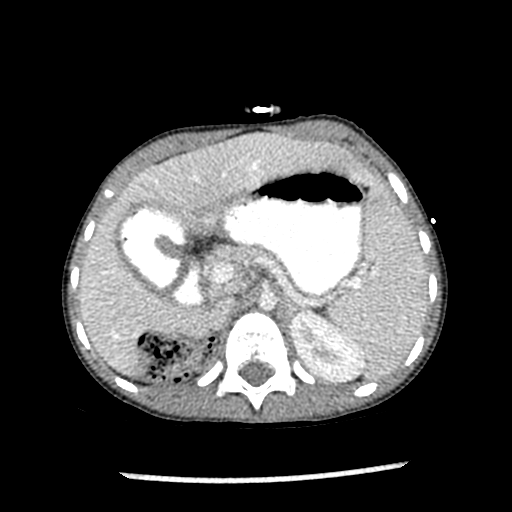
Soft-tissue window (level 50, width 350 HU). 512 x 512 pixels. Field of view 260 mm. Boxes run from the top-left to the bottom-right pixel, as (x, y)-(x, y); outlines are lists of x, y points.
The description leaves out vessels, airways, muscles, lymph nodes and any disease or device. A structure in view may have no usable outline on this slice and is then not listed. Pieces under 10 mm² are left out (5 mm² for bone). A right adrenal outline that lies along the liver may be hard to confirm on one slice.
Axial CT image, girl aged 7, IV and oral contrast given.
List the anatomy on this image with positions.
Liver: outline (254, 131) (272, 132) (299, 142) (321, 140) (337, 144) (350, 152) (379, 184) (370, 187) (328, 168) (299, 169) (268, 181) (249, 183) (206, 207) (196, 220) (157, 199) (132, 201) (120, 215) (113, 231) (113, 244) (122, 263) (145, 289) (164, 303) (177, 309) (206, 306) (213, 312) (207, 332) (198, 339) (176, 331) (145, 328) (136, 336) (133, 352) (135, 364) (141, 368) (143, 376) (135, 379) (115, 371) (92, 343) (80, 309) (84, 260) (106, 210) (140, 171) (191, 150)
Stomach: outline (312, 169) (346, 176) (362, 186) (366, 195) (359, 261) (345, 280) (323, 295) (310, 297) (303, 294) (269, 250) (224, 241) (214, 235) (178, 248) (166, 241) (162, 244) (164, 249) (177, 252) (183, 260) (179, 278) (162, 292) (143, 282) (118, 250) (118, 226) (128, 208) (137, 202) (157, 202) (190, 224) (197, 224) (205, 218) (208, 209) (248, 186)
Large intestine: outline (150, 329) (174, 333) (194, 341) (201, 340) (210, 333) (217, 333) (222, 338) (221, 347) (215, 361) (196, 376) (176, 385) (150, 384) (144, 380) (144, 369) (136, 361) (135, 356) (138, 337) (142, 332)
Duodenum: outline (187, 254) (195, 256) (202, 265) (201, 280) (205, 294) (205, 300) (201, 305) (196, 307) (183, 307) (175, 305) (167, 301) (164, 297) (164, 294) (173, 288) (183, 277) (185, 272)
Pancreas: outline (235, 279) (240, 280) (242, 282) (244, 286) (244, 289) (242, 291) (221, 298) (210, 298) (208, 294) (209, 290) (216, 286) (227, 284); (211, 244)-(270, 262)
Spinal canal: (241, 362)-(271, 384)
Left kidney: outline (304, 311) (314, 312) (329, 320) (352, 341) (364, 361) (363, 370) (357, 378) (348, 382) (327, 381) (315, 376) (305, 366) (290, 335) (292, 318)
Spleen: outline (381, 187) (387, 190) (413, 229) (425, 267) (427, 301) (417, 337) (402, 363) (387, 376) (366, 381) (364, 355) (350, 336) (330, 318) (329, 309) (339, 298) (359, 290) (364, 284) (368, 197) (372, 190)
Skeleton: (70, 267)-(78, 288); (76, 322)-(89, 348); (84, 221)-(94, 240); (115, 377)-(137, 392); (198, 362)-(222, 386); outline (256, 312) (268, 317) (277, 326) (286, 348) (289, 375) (295, 383) (292, 394) (284, 390) (272, 390) (264, 396) (257, 408) (240, 391) (224, 391) (221, 395) (217, 394) (227, 369) (226, 344) (229, 334) (240, 318) with a hole (252, 358) (267, 361) (275, 368) (274, 375) (258, 387) (251, 386) (236, 372) (242, 362); (293, 361)-(314, 383); (355, 382)-(376, 396); (389, 173)-(407, 202); (405, 337)-(423, 365); (419, 231)-(430, 252); (429, 274)-(437, 301)
Outer skin contour: outline (262, 111) (285, 116) (328, 114) (344, 118) (366, 132) (398, 165) (428, 214) (443, 254) (447, 303) (439, 338) (424, 366) (402, 390) (374, 407) (329, 421) (184, 423) (154, 417) (103, 388) (84, 367) (70, 342) (62, 310) (62, 275) (72, 238) (103, 179) (140, 144) (172, 129) (231, 123)